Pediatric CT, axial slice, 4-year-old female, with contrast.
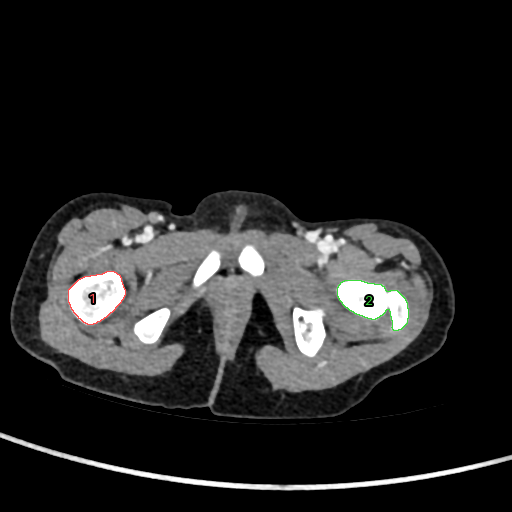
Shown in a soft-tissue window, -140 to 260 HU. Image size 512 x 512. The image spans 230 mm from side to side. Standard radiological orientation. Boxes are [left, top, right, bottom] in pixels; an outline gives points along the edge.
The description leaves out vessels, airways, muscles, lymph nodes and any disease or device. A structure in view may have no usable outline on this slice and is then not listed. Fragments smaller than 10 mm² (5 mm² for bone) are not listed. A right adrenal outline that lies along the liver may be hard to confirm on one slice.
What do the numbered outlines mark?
1: right proximal femur
2: left proximal femur
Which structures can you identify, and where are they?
Right proximal femur at outline 106,271 114,271 120,275 125,289 125,295 115,309 106,317 96,323 87,324 78,318 71,309 68,302 68,289 78,279 84,276 101,274. The left proximal femur is at outline 344,280 361,280 368,283 381,284 387,291 397,290 407,302 407,323 401,329 393,330 388,309 375,319 364,317 349,310 337,296 337,287. Other bones: outline 162,308 167,308 169,310 169,316 158,338 152,343 143,342 134,332 135,325 140,320; outline 212,251 215,251 219,254 219,266 207,279 198,286 196,286 194,285 194,277 196,272; outline 246,246 251,246 258,253 263,261 263,271 259,275 251,274 240,265 238,259 242,250; outline 296,307 302,310 311,311 315,315 321,317 325,336 322,344 313,356 308,356 304,354 299,349 296,343 293,324 293,311. Outer skin contour: outline 231,190 270,196 311,220 384,218 418,231 443,259 453,285 454,313 443,343 427,359 387,379 341,414 318,419 282,420 240,419 109,397 68,382 20,346 10,319 16,285 36,236 47,220 66,203 87,194 115,193 150,198 186,209 212,194.